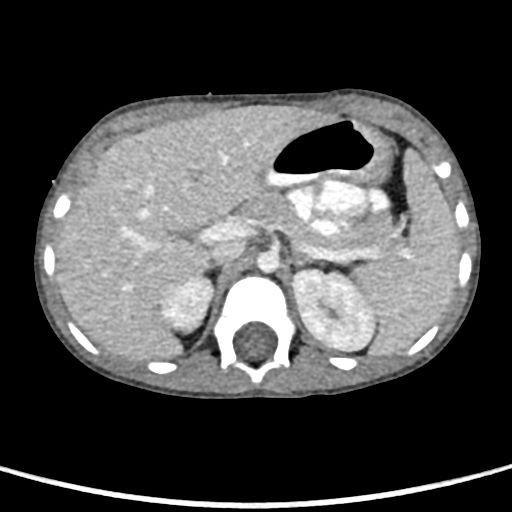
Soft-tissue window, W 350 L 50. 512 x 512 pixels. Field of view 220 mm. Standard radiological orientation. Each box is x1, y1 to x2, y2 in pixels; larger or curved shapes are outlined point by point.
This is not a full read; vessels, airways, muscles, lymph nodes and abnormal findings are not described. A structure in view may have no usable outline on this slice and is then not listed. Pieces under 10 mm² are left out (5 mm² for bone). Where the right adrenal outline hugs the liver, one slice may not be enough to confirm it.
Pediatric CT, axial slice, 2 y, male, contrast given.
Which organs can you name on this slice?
Spinal canal, liver, spleen, stomach, pancreas, duodenum, small intestine, right kidney and left kidney.
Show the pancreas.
Outline [271, 192, 276, 192, 287, 199, 295, 214, 310, 229, 323, 237, 344, 232, 357, 225, 367, 215, 375, 215, 384, 210, 389, 211, 395, 228, 383, 240, 371, 245, 350, 249, 328, 249, 301, 240, 283, 223, 268, 224, 258, 218, 242, 217, 235, 214, 245, 202, 258, 200]; x1=377 y1=235 x2=409 y2=261; about 7.2 cm² on this slice.
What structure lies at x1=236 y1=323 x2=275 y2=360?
Spinal canal.
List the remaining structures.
- Liver: outline [262, 105, 309, 108, 336, 114, 339, 118, 309, 125, 285, 137, 263, 165, 245, 197, 223, 215, 195, 231, 193, 243, 207, 252, 207, 268, 188, 277, 160, 305, 161, 317, 181, 342, 183, 353, 170, 359, 138, 361, 110, 352, 78, 324, 64, 303, 58, 286, 58, 235, 78, 192, 95, 172, 103, 154, 124, 138, 203, 114]; about 63.0 cm² on this slice
- Spleen: outline [408, 148, 413, 149, 430, 170, 451, 216, 459, 245, 455, 280, 437, 321, 406, 347, 373, 355, 369, 350, 379, 325, 350, 273, 374, 263, 397, 262, 410, 250, 412, 210, 407, 200, 403, 169, 403, 156]; about 19.9 cm² on this slice
- Stomach: outline [343, 117, 364, 122, 389, 140, 395, 161, 384, 182, 358, 184, 345, 179, 324, 179, 277, 189, 258, 180, 270, 158, 290, 136]; about 12.8 cm² on this slice
- Duodenum: x1=247 y1=184 x2=265 y2=200
- Small intestine: outline [329, 180, 346, 181, 362, 187, 381, 187, 387, 192, 392, 204, 374, 213, 366, 212, 357, 222, 340, 232, 322, 235, 304, 221, 295, 211, 294, 204, 284, 194, 301, 186]; about 7.1 cm² on this slice
- Right kidney: x1=162 y1=276 x2=213 y2=333; about 3.7 cm² on this slice
- Left kidney: outline [303, 270, 317, 270, 326, 275, 336, 273, 351, 283, 373, 318, 373, 332, 364, 347, 354, 350, 332, 347, 317, 339, 308, 330, 302, 319, 293, 286, 294, 275]; about 8.7 cm² on this slice
- Skeleton: x1=44 y1=247 x2=54 y2=274; x1=53 y1=195 x2=69 y2=217; outline [69, 324, 72, 324, 87, 339, 96, 350, 96, 353, 85, 348, 77, 340, 72, 333]; x1=149 y1=362 x2=175 y2=373; outline [248, 277, 269, 280, 279, 288, 285, 303, 285, 314, 293, 326, 287, 350, 288, 365, 281, 363, 269, 368, 257, 382, 236, 364, 241, 363, 248, 368, 258, 370, 267, 363, 273, 362, 278, 347, 278, 335, 275, 330, 259, 320, 243, 323, 232, 337, 235, 360, 224, 368, 221, 365, 222, 353, 215, 333, 215, 327, 222, 316, 230, 289, 237, 282]; x1=330 y1=357 x2=355 y2=369; outline [434, 327, 436, 327, 437, 329, 433, 337, 422, 348, 411, 354, 409, 353, 410, 349, 420, 338]; x1=434 y1=162 x2=450 y2=177; x1=455 y1=203 x2=468 y2=226; x1=459 y1=254 x2=470 y2=284
- Outer skin contour: outline [344, 88, 387, 94, 419, 111, 451, 147, 471, 190, 481, 248, 477, 286, 460, 327, 433, 358, 400, 377, 344, 393, 297, 398, 206, 399, 167, 395, 115, 381, 83, 364, 64, 346, 50, 326, 38, 297, 34, 276, 36, 227, 44, 198, 62, 163, 97, 121, 126, 104, 163, 96, 313, 92]